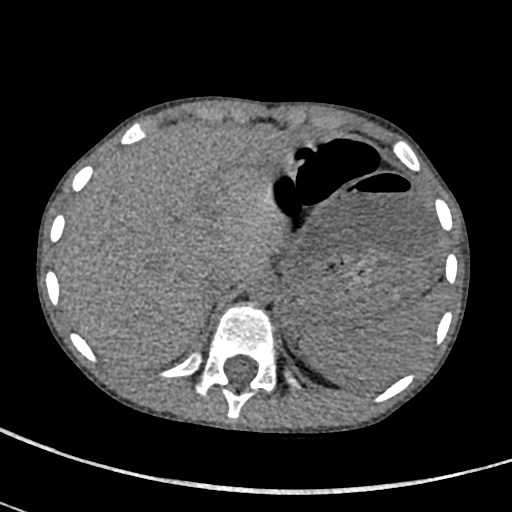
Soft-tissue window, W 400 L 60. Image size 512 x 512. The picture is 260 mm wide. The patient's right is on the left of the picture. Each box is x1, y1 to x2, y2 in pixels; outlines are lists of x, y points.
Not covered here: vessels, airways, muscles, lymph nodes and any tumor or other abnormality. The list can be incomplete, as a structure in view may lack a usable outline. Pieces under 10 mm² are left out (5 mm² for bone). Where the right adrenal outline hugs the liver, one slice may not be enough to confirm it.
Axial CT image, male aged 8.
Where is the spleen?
Outline [438, 283, 445, 285, 447, 300, 428, 351, 415, 366, 384, 387, 371, 391, 348, 389, 319, 373, 301, 355, 299, 342, 304, 336, 362, 326, 414, 304]; area 21.1 cm².
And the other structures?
- Vertebral canal: outline [234, 354, 246, 354, 253, 358, 257, 363, 257, 372, 252, 380, 246, 385, 239, 386, 233, 384, 228, 379, 225, 373, 224, 368, 226, 360]
- Liver: outline [189, 121, 323, 130, 287, 151, 269, 177, 269, 196, 287, 229, 287, 239, 279, 252, 234, 290, 212, 303, 200, 331, 180, 356, 156, 367, 118, 367, 86, 342, 66, 312, 57, 271, 61, 239, 81, 192, 104, 165, 146, 136]; area 106.4 cm²
- Stomach: outline [384, 170, 405, 174, 429, 200, 444, 245, 439, 276, 409, 303, 361, 323, 298, 333, 282, 300, 282, 257, 331, 197, 356, 180]; area 49.5 cm²
- Large bowel: outline [330, 132, 346, 134, 373, 145, 382, 156, 382, 166, 335, 191, 292, 237, 288, 223, 272, 196, 272, 177, 291, 151, 316, 136]; area 16.0 cm²
- Left adrenal: outline [279, 312, 286, 335, 298, 356, 295, 356, 290, 351, 282, 335, 278, 323]
- Bone: x1=46 y1=272 x2=58 y2=304; x1=50 y1=215 x2=64 y2=241; x1=71 y1=334 x2=94 y2=360; x1=72 y1=167 x2=92 y2=190; x1=122 y1=124 x2=144 y2=143; outline [193, 354, 198, 355, 200, 361, 196, 369, 191, 373, 171, 377, 162, 375, 164, 372, 183, 363]; outline [248, 306, 260, 310, 267, 317, 271, 327, 271, 349, 275, 373, 273, 387, 270, 390, 262, 387, 253, 388, 250, 384, 257, 375, 259, 364, 246, 353, 236, 353, 227, 357, 223, 363, 227, 383, 215, 382, 207, 388, 205, 394, 200, 393, 197, 387, 202, 383, 221, 318, 230, 308]; outline [224, 390, 227, 390, 235, 396, 240, 396, 247, 393, 251, 394, 239, 408, 237, 417, 230, 417, 228, 415, 229, 403, 223, 392]; x1=376 y1=376 x2=412 y2=401; outline [399, 142, 405, 143, 413, 152, 419, 165, 418, 169, 415, 170, 410, 168, 398, 157, 394, 151, 394, 147]; x1=435 y1=200 x2=451 y2=229; x1=437 y1=312 x2=451 y2=343; x1=446 y1=254 x2=457 y2=282
- Body surface (skin): outline [197, 96, 323, 102, 369, 112, 410, 136, 453, 194, 463, 216, 469, 244, 469, 285, 459, 331, 447, 357, 430, 381, 380, 421, 348, 431, 294, 438, 196, 427, 155, 417, 132, 409, 102, 391, 73, 363, 52, 334, 38, 296, 36, 252, 42, 214, 55, 187, 85, 152, 130, 116, 156, 104]